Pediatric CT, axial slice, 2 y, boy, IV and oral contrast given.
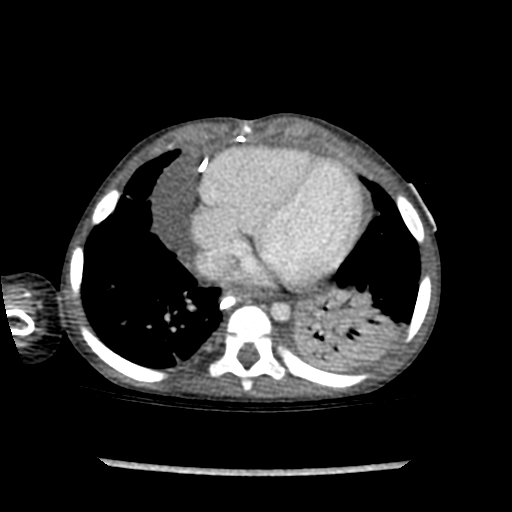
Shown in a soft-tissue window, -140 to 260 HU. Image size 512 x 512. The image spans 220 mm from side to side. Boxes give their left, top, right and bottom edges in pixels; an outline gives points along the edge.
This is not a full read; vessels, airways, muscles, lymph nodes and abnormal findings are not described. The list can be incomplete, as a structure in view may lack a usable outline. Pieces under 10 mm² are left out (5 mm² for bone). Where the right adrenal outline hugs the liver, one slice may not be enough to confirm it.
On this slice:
| Organ or tissue | Where |
|---|---|
| Spinal canal | left=238, top=343, right=259, bottom=365 |
| Right lung | outline (174, 151) (176, 155) (161, 169) (144, 200) (149, 205) (151, 217) (147, 231) (187, 271) (195, 282) (195, 288) (218, 291) (215, 303) (220, 317) (215, 328) (202, 341) (195, 340) (197, 346) (188, 356) (184, 358) (172, 351) (172, 363) (157, 367) (138, 363) (115, 351) (92, 325) (82, 298) (84, 251) (92, 231) (113, 217) (121, 198) (134, 199) (125, 192) (125, 188) (136, 171) with a hole (184, 289) (188, 290) (200, 310) (196, 314) (182, 311) (175, 316) (173, 318) (178, 324) (183, 321) (187, 327) (170, 334) (161, 316) (167, 302) (173, 302) (172, 308) (182, 302) (180, 293) |
| Left lung | outline (366, 181) (376, 184) (392, 200) (417, 245) (417, 293) (408, 321) (396, 320) (377, 306) (368, 285) (359, 288) (353, 281) (341, 281) (337, 277) (342, 264) (370, 223) (380, 214) |
| Heart | outline (256, 143) (314, 150) (344, 165) (359, 183) (364, 202) (359, 233) (335, 268) (317, 283) (301, 287) (243, 285) (208, 277) (197, 266) (192, 217) (204, 165) (227, 146) |
| Esophagus | left=220, top=289, right=242, bottom=310 |
| Skeleton | left=7, top=308, right=34, bottom=335; left=70, top=248, right=82, bottom=291; outline (83, 329) (89, 332) (105, 347) (121, 358) (143, 368) (158, 372) (163, 376) (157, 381) (140, 381) (118, 371) (104, 361) (92, 349) (84, 337); left=93, top=190, right=118, bottom=222; outline (245, 306) (259, 308) (266, 316) (270, 329) (263, 336) (271, 342) (272, 356) (284, 369) (283, 375) (278, 379) (267, 373) (251, 377) (252, 383) (249, 390) (243, 388) (242, 379) (233, 372) (225, 371) (213, 375) (210, 370) (211, 366) (224, 356) (227, 337) (236, 335) (234, 332) (228, 331) (231, 316) with a hole (246, 341) (252, 341) (260, 355) (259, 359) (248, 370) (243, 368) (236, 357) (237, 351); outline (280, 348) (283, 350) (287, 350) (304, 363) (322, 371) (339, 375) (364, 377) (351, 385) (343, 387) (328, 386) (311, 381) (304, 377) (295, 375) (289, 370) (288, 366) (284, 361) (284, 357) (282, 355); outline (399, 197) (404, 198) (411, 205) (417, 214) (423, 229) (423, 237) (421, 240) (418, 240) (414, 236) (404, 221) (398, 207); outline (425, 278) (428, 278) (430, 283) (430, 296) (428, 306) (423, 320) (417, 331) (411, 338) (408, 339) (420, 285) |
| Outer skin contour | outline (270, 114) (303, 114) (350, 132) (368, 144) (404, 178) (427, 207) (435, 230) (439, 260) (439, 303) (429, 336) (408, 366) (380, 391) (359, 400) (191, 400) (137, 391) (102, 378) (65, 335) (49, 358) (33, 364) (24, 362) (1, 308) (4, 304) (1, 278) (29, 272) (42, 275) (56, 286) (88, 205) (104, 181) (143, 140) (190, 120) (218, 116) (250, 119) |